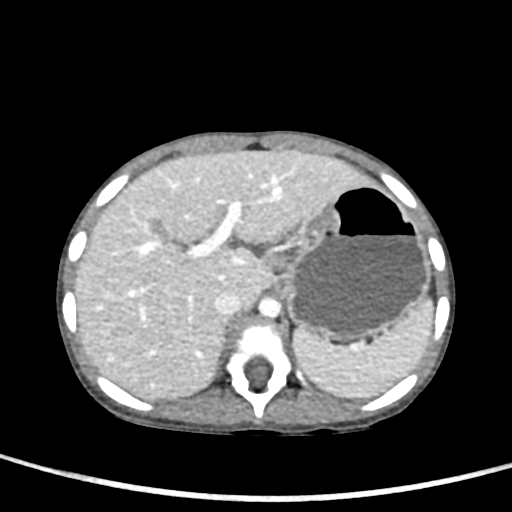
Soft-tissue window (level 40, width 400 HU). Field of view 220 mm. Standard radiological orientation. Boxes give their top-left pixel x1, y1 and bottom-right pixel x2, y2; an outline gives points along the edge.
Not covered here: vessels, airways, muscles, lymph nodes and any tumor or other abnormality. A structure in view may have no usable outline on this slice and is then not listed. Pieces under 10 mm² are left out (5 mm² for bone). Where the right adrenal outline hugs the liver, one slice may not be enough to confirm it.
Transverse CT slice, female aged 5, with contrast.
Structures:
- Spinal canal: x1=244 y1=356 x2=272 y2=383
- Liver: outline [248, 150, 321, 154, 346, 162, 375, 181, 341, 187, 301, 225, 265, 244, 252, 246, 232, 236, 230, 246, 233, 250, 247, 247, 268, 264, 274, 279, 272, 285, 259, 295, 248, 312, 228, 320, 217, 372, 207, 387, 167, 402, 140, 400, 94, 364, 82, 341, 75, 288, 89, 236, 103, 211, 150, 167, 183, 156] with a hole [152, 211, 162, 214, 169, 223, 175, 239, 172, 244, 158, 245, 143, 229, 143, 217]
- Gallbladder: x1=144 y1=214 x2=172 y2=244
- Spleen: outline [428, 296, 432, 301, 433, 321, 423, 352, 412, 370, 385, 391, 369, 398, 331, 395, 311, 382, 298, 365, 292, 348, 293, 333, 297, 328, 334, 344, 362, 346, 390, 330]
- Stomach: outline [364, 184, 381, 186, 410, 214, 427, 248, 430, 282, 422, 299, 393, 323, 356, 339, 337, 339, 294, 322, 285, 300, 285, 277, 293, 260, 315, 239, 309, 231, 312, 222, 342, 190]
- Bones: x1=62 y1=293 x2=75 y2=329; x1=69 y1=233 x2=85 y2=259; x1=97 y1=176 x2=126 y2=204; outline [101, 378, 108, 380, 135, 399, 147, 404, 149, 407, 147, 409, 137, 409, 115, 400, 108, 395, 100, 386, 99, 380]; outline [254, 326, 267, 326, 278, 336, 281, 349, 289, 363, 284, 384, 268, 400, 260, 415, 255, 413, 252, 404, 236, 390, 228, 368, 232, 357, 239, 351, 239, 343, 244, 332] with a hole [256, 353, 263, 354, 273, 365, 268, 388, 260, 394, 252, 393, 248, 389, 242, 370, 244, 362]; outline [410, 376, 413, 376, 415, 381, 411, 388, 402, 396, 391, 403, 376, 409, 368, 409, 366, 407, 368, 404, 382, 396, 401, 381]; x1=383 y1=175 x2=415 y2=206; x1=428 y1=239 x2=444 y2=268; x1=436 y1=298 x2=449 y2=336
- Skin surface: outline [272, 130, 320, 134, 375, 156, 408, 184, 427, 209, 447, 247, 455, 288, 453, 326, 437, 370, 403, 410, 376, 425, 353, 432, 304, 435, 261, 431, 194, 433, 139, 425, 113, 415, 91, 396, 79, 380, 58, 324, 58, 267, 76, 218, 113, 172, 150, 148, 203, 132]